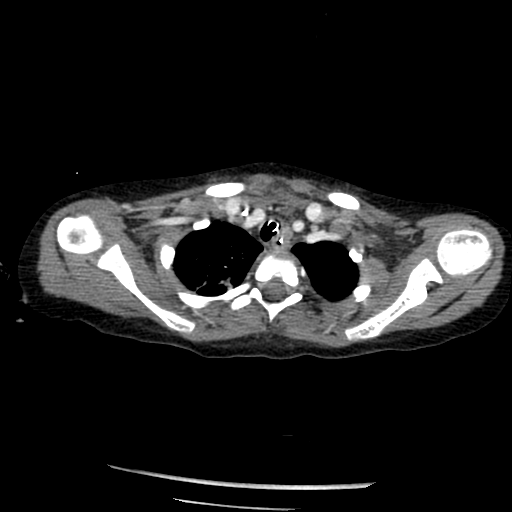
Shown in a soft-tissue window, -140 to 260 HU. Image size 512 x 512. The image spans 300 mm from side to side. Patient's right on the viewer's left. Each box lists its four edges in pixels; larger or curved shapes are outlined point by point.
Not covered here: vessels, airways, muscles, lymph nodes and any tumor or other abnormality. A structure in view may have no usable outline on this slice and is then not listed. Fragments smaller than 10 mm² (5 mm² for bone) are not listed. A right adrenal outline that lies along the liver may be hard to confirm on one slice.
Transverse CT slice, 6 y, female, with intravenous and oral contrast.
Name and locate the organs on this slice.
Spinal canal: left=264, top=279, right=283, bottom=300
Right lung: outline (216, 220) (246, 231) (258, 243) (259, 251) (241, 282) (228, 285) (217, 295) (203, 295) (187, 287) (178, 278) (173, 263) (179, 242) (190, 232) (202, 230); about 16.0 cm² on this slice
Left lung: outline (322, 240) (341, 244) (347, 250) (349, 257) (358, 269) (358, 279) (355, 286) (348, 295) (339, 300) (327, 299) (314, 289) (304, 267) (292, 250) (299, 243) (312, 244); about 9.3 cm² on this slice
Esophagus: left=271, top=233, right=289, bottom=249
Skeleton: left=57, top=216, right=101, bottom=253; outline (116, 244) (119, 246) (120, 251) (132, 273) (135, 285) (141, 293) (163, 310) (171, 312) (191, 322) (194, 326) (190, 331) (170, 327) (135, 294) (123, 285) (111, 271) (98, 266) (97, 264) (101, 256); left=160, top=245, right=174, bottom=268; outline (243, 284) (247, 284) (248, 287) (243, 292) (238, 294) (236, 296) (237, 298) (242, 295) (248, 295) (253, 288) (256, 288) (259, 291) (261, 294) (261, 299) (268, 305) (278, 304) (293, 293) (300, 294) (301, 298) (298, 301) (281, 309) (270, 319) (268, 310) (254, 297) (250, 298) (249, 303) (242, 307) (233, 309) (231, 305) (235, 299) (234, 296) (228, 300) (212, 299) (198, 308) (194, 308) (188, 305) (179, 296) (179, 293) (183, 292) (203, 297) (214, 298) (224, 294) (230, 289) (236, 288); left=193, top=219, right=209, bottom=229; left=206, top=183, right=243, bottom=197; left=256, top=256, right=298, bottom=286; left=328, top=192, right=359, bottom=209; outline (426, 258) (435, 268) (442, 280) (441, 282) (430, 280) (426, 283) (426, 298) (420, 304) (404, 311) (384, 326) (376, 335) (370, 337) (353, 336) (349, 338) (345, 332) (346, 330) (362, 324) (387, 309) (405, 289) (412, 270); left=349, top=248, right=362, bottom=262; left=354, top=284, right=370, bottom=301; left=437, top=230, right=490, bottom=274
Outer skin contour: outline (252, 162) (290, 164) (381, 194) (425, 203) (454, 204) (488, 216) (510, 231) (510, 298) (488, 324) (444, 343) (340, 359) (313, 356) (289, 359) (206, 357) (171, 345) (110, 335) (78, 321) (37, 313) (24, 304) (16, 280) (16, 263) (32, 227) (55, 202) (105, 184) (184, 177)